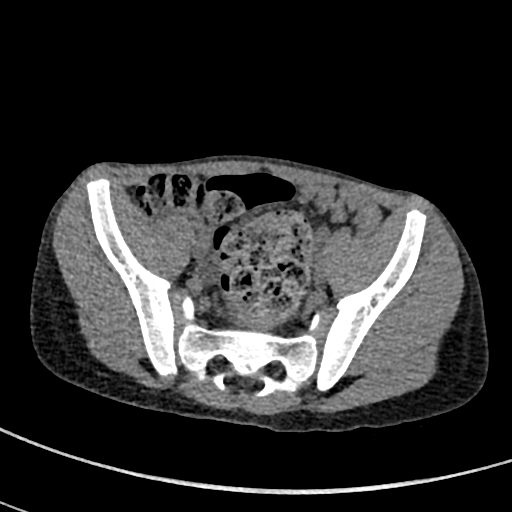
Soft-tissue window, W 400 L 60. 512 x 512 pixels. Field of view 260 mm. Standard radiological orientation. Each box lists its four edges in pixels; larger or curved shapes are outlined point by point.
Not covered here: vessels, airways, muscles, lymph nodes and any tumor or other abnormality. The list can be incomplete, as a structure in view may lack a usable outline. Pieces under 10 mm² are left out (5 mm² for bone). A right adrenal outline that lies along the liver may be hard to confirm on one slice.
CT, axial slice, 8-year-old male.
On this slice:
The large bowel is at outline (165, 171) (192, 174) (202, 181) (214, 174) (265, 171) (305, 185) (345, 187) (373, 200) (384, 217) (365, 235) (358, 234) (352, 223) (334, 223) (297, 201) (224, 223) (208, 222) (203, 207) (198, 213) (173, 213) (149, 218) (132, 203) (130, 188) (150, 174). The rectum is at outline (281, 208) (303, 212) (311, 224) (315, 251) (305, 299) (296, 314) (278, 327) (255, 330) (235, 325) (226, 317) (214, 286) (212, 230) (222, 224) (251, 220). Bone: outline (100, 179) (109, 183) (115, 221) (132, 255) (146, 270) (169, 283) (167, 298) (173, 317) (175, 373) (163, 375) (154, 366) (128, 289) (96, 236) (87, 185); outline (188, 325) (209, 332) (254, 332) (284, 339) (311, 336) (315, 340) (316, 350) (314, 369) (294, 390) (275, 389) (260, 396) (257, 394) (265, 387) (263, 378) (267, 377) (278, 383) (286, 380) (288, 373) (285, 365) (279, 359) (272, 359) (255, 371) (243, 374) (223, 354) (217, 353) (205, 362) (201, 379) (195, 370) (182, 361) (178, 350) (180, 337); left=182, top=297, right=193, bottom=319; left=214, top=374, right=224, bottom=389; left=310, top=315, right=319, bottom=329; outline (412, 210) (423, 214) (425, 223) (418, 257) (410, 276) (374, 320) (345, 371) (330, 387) (320, 389) (317, 375) (327, 335) (339, 312) (339, 301) (364, 290) (379, 277) (396, 251) (407, 214). The body surface (skin) is at outline (216, 155) (260, 156) (312, 164) (382, 186) (414, 192) (432, 202) (461, 240) (479, 281) (488, 340) (488, 368) (478, 392) (456, 409) (419, 421) (352, 431) (289, 433) (132, 407) (80, 389) (50, 372) (38, 358) (32, 344) (29, 305) (42, 230) (59, 196) (78, 174) (101, 162) (167, 164).